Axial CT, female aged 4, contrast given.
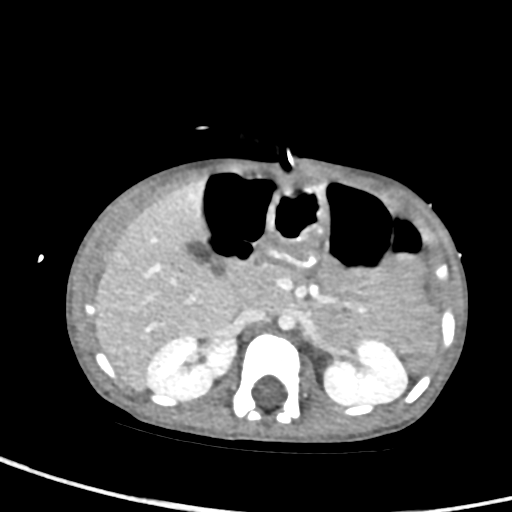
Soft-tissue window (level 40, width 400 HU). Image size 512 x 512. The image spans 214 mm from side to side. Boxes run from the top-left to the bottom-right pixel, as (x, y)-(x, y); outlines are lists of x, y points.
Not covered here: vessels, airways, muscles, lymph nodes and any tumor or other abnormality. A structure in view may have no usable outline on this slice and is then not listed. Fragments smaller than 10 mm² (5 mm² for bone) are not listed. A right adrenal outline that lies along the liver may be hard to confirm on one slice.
Structures:
The liver is at outline (202, 177) (199, 218) (204, 236) (187, 238) (182, 248) (212, 278) (228, 278) (241, 309) (231, 322) (205, 336) (181, 334) (161, 343) (149, 357) (143, 371) (147, 389) (136, 391) (118, 376) (98, 341) (95, 323) (98, 286) (116, 244) (130, 222) (153, 202). Right kidney at outline (183, 336) (195, 338) (198, 359) (201, 363) (206, 361) (211, 348) (217, 343) (227, 339) (234, 340) (236, 343) (234, 357) (225, 373) (213, 382) (207, 392) (190, 400) (178, 400) (156, 393) (148, 386) (145, 377) (146, 368) (158, 349) (166, 342). The gallbladder is at outline (191, 239) (201, 240) (206, 245) (209, 251) (225, 265) (227, 268) (227, 273) (223, 277) (214, 277) (203, 264) (186, 252) (184, 245) (188, 240). The large bowel is at outline (223, 170) (264, 172) (281, 180) (267, 213) (266, 241) (245, 260) (221, 260) (206, 240) (201, 218) (202, 193) (208, 176); outline (333, 179) (378, 194) (418, 227) (433, 261) (439, 293) (437, 311) (426, 302) (423, 290) (425, 266) (419, 256) (368, 268) (345, 268) (328, 256) (325, 248) (328, 216) (324, 185); (402, 354)-(430, 378). Duodenum at outline (267, 245) (291, 249) (311, 248) (317, 245) (320, 254) (319, 261) (310, 271) (274, 261) (257, 261) (252, 270) (249, 285) (249, 295) (255, 307) (249, 307) (241, 302) (232, 287) (228, 262) (245, 262) (259, 249). Pancreas: (251, 262)-(308, 311). The vertebral canal is at (252, 377)-(286, 408). Stomach at outline (295, 182) (314, 184) (320, 188) (323, 195) (325, 233) (318, 242) (312, 245) (285, 245) (275, 241) (270, 236) (268, 222) (276, 194) (284, 186). Small bowel: outline (323, 255) (345, 270) (372, 269) (418, 257) (423, 263) (421, 290) (425, 304) (432, 312) (440, 314) (436, 352) (432, 355) (407, 352) (400, 357) (388, 343) (376, 337) (362, 337) (353, 350) (323, 338) (313, 319) (316, 308) (334, 304) (359, 314) (368, 311) (361, 303) (320, 289) (317, 269). Left kidney: outline (365, 338) (379, 340) (395, 353) (406, 371) (408, 385) (390, 403) (340, 405) (331, 399) (324, 388) (324, 370) (337, 360) (347, 360) (359, 366) (356, 347). Bone: (86, 305)-(94, 313); (96, 353)-(114, 377); (152, 394)-(176, 405); outline (263, 334) (287, 340) (298, 354) (299, 415) (295, 418) (292, 417) (288, 423) (277, 419) (277, 415) (284, 410) (288, 391) (286, 386) (272, 374) (265, 374) (257, 379) (250, 391) (254, 401) (253, 409) (259, 414) (259, 419) (250, 420) (247, 413) (240, 417) (234, 411) (233, 400) (240, 386) (246, 350) (255, 338); (345, 405)-(372, 415); (405, 376)-(429, 402); (436, 265)-(446, 277); (442, 312)-(454, 345). Body surface (skin): outline (215, 158) (268, 163) (280, 170) (291, 168) (305, 158) (370, 171) (406, 186) (439, 217) (463, 265) (468, 294) (467, 326) (461, 353) (448, 380) (428, 409) (411, 424) (383, 437) (341, 445) (223, 441) (143, 423) (107, 401) (89, 382) (72, 349) (65, 312) (68, 275) (82, 239) (99, 214) (132, 185) (179, 164).